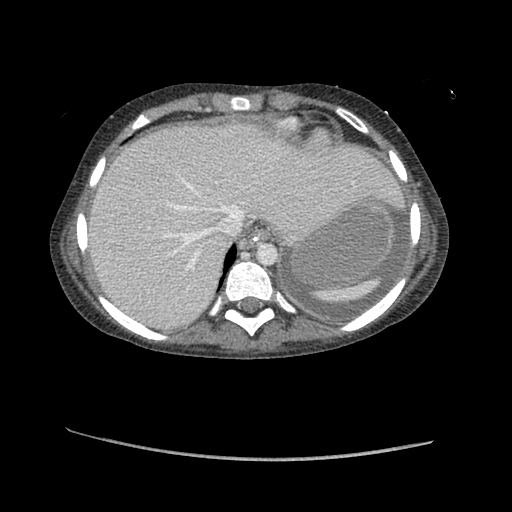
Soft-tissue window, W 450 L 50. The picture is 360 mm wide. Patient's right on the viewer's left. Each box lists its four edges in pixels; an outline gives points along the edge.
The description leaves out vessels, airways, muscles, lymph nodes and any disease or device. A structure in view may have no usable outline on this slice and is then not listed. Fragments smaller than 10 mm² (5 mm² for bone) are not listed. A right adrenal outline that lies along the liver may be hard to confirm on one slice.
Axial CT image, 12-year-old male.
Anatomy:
- Liver: outline (236, 121) (255, 124) (281, 142) (303, 151) (337, 146) (366, 150) (393, 175) (405, 205) (400, 210) (380, 198) (361, 197) (289, 247) (268, 223) (249, 219) (226, 249) (213, 297) (200, 316) (189, 326) (174, 332) (146, 325) (115, 305) (96, 276) (90, 253) (89, 219) (98, 186) (117, 155) (151, 132) (186, 125) (226, 125)
- Right lung: left=224, top=248, right=235, bottom=268
- Vertebral canal: outline (246, 297) (253, 297) (257, 299) (259, 302) (259, 308) (256, 311) (249, 313) (242, 310) (241, 302)
- Esophagus: outline (253, 226) (262, 228) (266, 233) (266, 237) (265, 240) (258, 245) (249, 246) (245, 241) (245, 235) (247, 231)
- Heart: outline (287, 114) (305, 115) (320, 122) (331, 131) (333, 136) (332, 141) (329, 144) (320, 147) (307, 147) (293, 143) (275, 134) (270, 128) (272, 120)
- Stomach: outline (367, 200) (382, 203) (392, 218) (392, 242) (384, 258) (367, 274) (343, 287) (319, 288) (300, 282) (290, 266) (293, 250) (342, 212)
- Spleen: outline (371, 279) (378, 279) (378, 285) (364, 295) (354, 299) (346, 301) (325, 301) (319, 299) (316, 296) (316, 293) (319, 291) (340, 290) (349, 288)
- Bone: outline (80, 214) (85, 218) (88, 234) (88, 242) (83, 250) (77, 242) (77, 219); outline (102, 158) (105, 160) (103, 171) (97, 182) (94, 185) (91, 185) (90, 178) (92, 173) (98, 162); outline (100, 298) (103, 298) (108, 301) (127, 316) (140, 323) (149, 330) (164, 336) (164, 338) (156, 340) (144, 337) (123, 326) (105, 309) (100, 301); left=132, top=115, right=149, bottom=128; left=211, top=298, right=221, bottom=314; outline (268, 308) (273, 312) (273, 317) (260, 325) (252, 335) (250, 335) (239, 324) (227, 319) (225, 316) (228, 310) (234, 310) (245, 318) (254, 318) (257, 317) (262, 311); outline (248, 261) (262, 268) (267, 275) (272, 289) (268, 299) (262, 299) (253, 295) (246, 295) (240, 299) (233, 300) (228, 297) (226, 293) (226, 287) (228, 276) (231, 270) (237, 264); left=231, top=97, right=249, bottom=109; left=276, top=293, right=294, bottom=311; outline (338, 108) (356, 117) (366, 127) (367, 131) (364, 132) (356, 128) (337, 112); outline (402, 280) (404, 281) (404, 284) (397, 297) (381, 314) (357, 329) (349, 331) (343, 329) (346, 325) (373, 307); outline (390, 151) (396, 155) (405, 169) (406, 178) (404, 180) (398, 175) (390, 161); outline (414, 204) (417, 205) (420, 213) (420, 232) (416, 242) (413, 241) (410, 230) (410, 211)
- Body surface (skin): outline (190, 82) (248, 86) (328, 84) (359, 94) (382, 109) (413, 148) (439, 197) (447, 220) (447, 254) (437, 282) (425, 300) (403, 319) (359, 341) (316, 353) (268, 359) (222, 359) (164, 353) (109, 335) (88, 322) (67, 298) (52, 263) (50, 231) (56, 213) (88, 144) (113, 112) (148, 92)